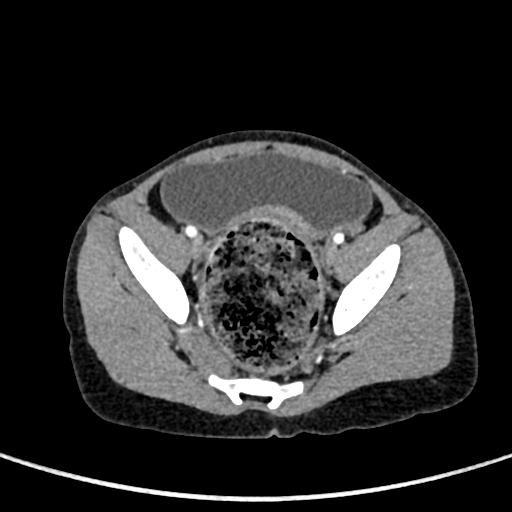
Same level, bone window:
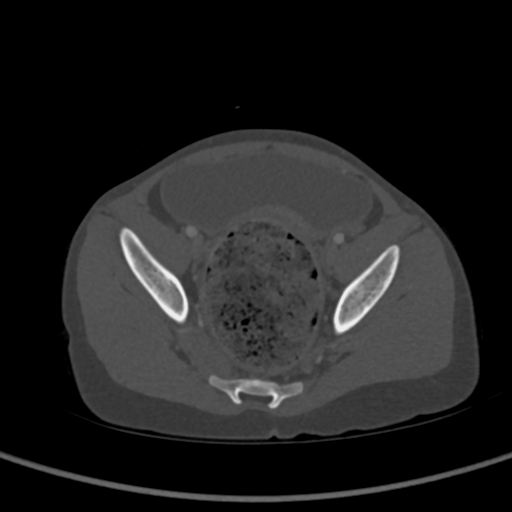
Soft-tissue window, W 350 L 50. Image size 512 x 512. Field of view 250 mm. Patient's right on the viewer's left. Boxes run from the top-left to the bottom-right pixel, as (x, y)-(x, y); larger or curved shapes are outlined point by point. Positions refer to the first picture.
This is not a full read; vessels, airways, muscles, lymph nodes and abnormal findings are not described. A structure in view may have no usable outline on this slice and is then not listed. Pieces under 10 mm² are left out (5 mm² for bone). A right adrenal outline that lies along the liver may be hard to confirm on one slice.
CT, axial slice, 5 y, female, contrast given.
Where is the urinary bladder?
Outline (258, 151) (293, 154) (355, 176) (371, 191) (369, 211) (355, 223) (317, 232) (286, 209) (263, 206) (245, 213) (222, 229) (209, 231) (178, 218) (165, 207) (161, 198) (161, 182) (174, 166).
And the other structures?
- Rectum: outline (260, 216) (278, 219) (303, 237) (317, 260) (324, 286) (321, 316) (313, 343) (297, 363) (275, 374) (251, 371) (233, 361) (212, 336) (202, 301) (203, 271) (216, 243) (237, 222)
- Uterus and cervix: outline (270, 207) (278, 208) (294, 215) (302, 222) (303, 229) (297, 229) (285, 221) (270, 215) (253, 215) (245, 218) (244, 217) (252, 211)
- Skeleton: outline (123, 227) (132, 230) (150, 253) (180, 281) (188, 300) (188, 313) (183, 323) (178, 323) (170, 318) (133, 274) (120, 245) (119, 233); outline (211, 375) (223, 380) (259, 379) (274, 382) (279, 386) (300, 382) (303, 388) (300, 393) (283, 399) (279, 405) (273, 409) (268, 407) (268, 404) (272, 400) (270, 395) (252, 394) (243, 391) (238, 394) (241, 403) (235, 404) (223, 390) (210, 384) (208, 379); outline (392, 244) (399, 247) (400, 255) (395, 274) (388, 288) (375, 305) (353, 327) (341, 334) (337, 334) (333, 327) (333, 314) (344, 288)
- Outer skin contour: outline (248, 129) (296, 131) (343, 148) (416, 203) (444, 232) (467, 279) (477, 336) (478, 373) (472, 389) (461, 401) (441, 411) (382, 427) (278, 439) (200, 439) (131, 428) (103, 419) (86, 404) (72, 369) (62, 313) (65, 264) (78, 227) (103, 195) (169, 155) (217, 134)